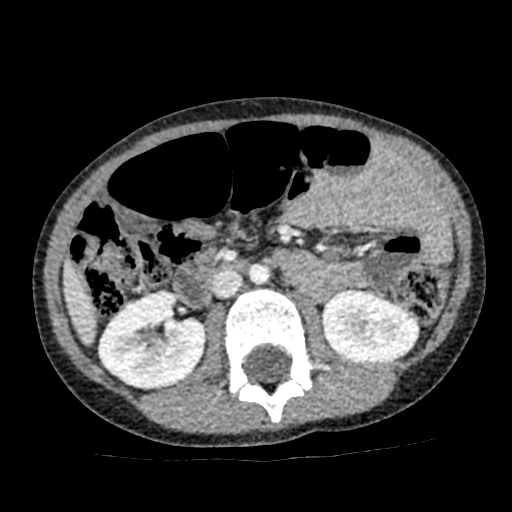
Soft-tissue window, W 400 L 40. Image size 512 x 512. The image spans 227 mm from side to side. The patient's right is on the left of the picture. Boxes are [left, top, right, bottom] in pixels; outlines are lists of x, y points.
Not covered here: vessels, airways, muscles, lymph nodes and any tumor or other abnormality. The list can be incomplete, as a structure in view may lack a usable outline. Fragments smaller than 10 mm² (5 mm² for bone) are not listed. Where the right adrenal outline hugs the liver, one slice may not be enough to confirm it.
Pediatric CT, axial slice, 5 y, male, with intravenous contrast.
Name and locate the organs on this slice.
Liver: outline 64,258 68,259 77,275 87,296 95,319 95,335 93,341 88,346 84,345 80,340 72,325 68,313 63,289. Large intestine: outline 264,119 291,120 301,130 299,157 279,201 251,213 225,211 204,220 172,221 172,224 214,248 204,255 180,262 166,283 147,289 112,317 99,320 68,254 70,237 86,203 92,198 105,200 124,229 145,234 165,220 132,209 109,194 108,179 120,164 137,152 181,136 216,130 232,122; outline 415,263 428,263 453,268 451,285 445,305 439,317 430,326 423,325 404,307 394,302 391,297 393,289 406,269. Right kidney at outline 161,290 173,292 175,301 166,312 141,329 142,337 150,343 167,340 190,317 203,326 203,349 195,366 179,381 153,388 136,387 119,379 102,363 98,353 100,338 105,327 125,308. The small intestine is at outline 101,188 104,188 108,196 120,206 143,216 158,220 159,222 145,231 127,229 120,221 112,204 106,198 99,194; [179, 222, 218, 240]; outline 308,122 364,130 384,139 407,157 428,181 451,222 452,262 413,261 389,290 344,288 319,305 300,297 272,260 273,250 290,248 335,260 352,260 371,251 383,239 379,234 352,236 311,231 277,218 302,160 303,128. The duodenum is at outline 208,256 213,256 224,261 235,261 244,258 249,263 249,271 247,274 234,269 218,271 211,280 209,304 203,308 194,309 183,302 174,289 174,274 181,265. Left kidney: outline 348,290 365,292 387,300 416,322 418,336 406,354 386,363 368,365 350,361 330,346 322,325 323,308 334,295. The skeleton is at outline 257,290 276,292 293,304 303,330 305,354 311,365 311,386 303,390 303,395 286,401 276,422 259,403 241,400 240,388 235,392 230,390 231,366 226,347 226,321 238,298 with a hole 263,342 282,345 292,356 291,379 271,396 260,387 247,383 240,367 243,356. Outer skin contour at outline 259,97 308,99 356,110 402,126 437,148 463,178 479,215 485,252 485,288 479,315 465,346 444,377 412,405 378,422 257,447 181,447 140,437 106,421 83,404 60,378 46,354 36,322 32,285 34,256 42,227 52,206 70,182 98,156 135,130 193,106.